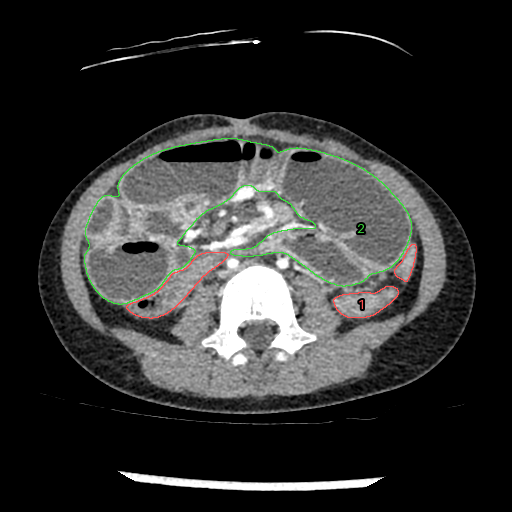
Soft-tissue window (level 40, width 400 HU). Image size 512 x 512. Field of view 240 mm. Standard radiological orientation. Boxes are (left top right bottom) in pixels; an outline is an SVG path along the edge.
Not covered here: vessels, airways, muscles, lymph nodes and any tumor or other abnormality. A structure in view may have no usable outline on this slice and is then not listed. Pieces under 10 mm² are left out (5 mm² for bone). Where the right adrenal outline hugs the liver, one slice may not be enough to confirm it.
Transverse CT slice, female, 5 years old, with intravenous contrast.
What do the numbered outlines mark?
1: large intestine
2: small intestine
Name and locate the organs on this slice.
- Small intestine: outline M221 138L266 144L278 152L296 147L316 150L363 168L390 190L409 215L411 232L403 253L391 267L372 273L359 283L345 286L322 279L282 252L233 255L231 250L251 248L273 232L315 227L274 191H258L244 185L229 199L203 213L185 232L177 243L189 246L195 252L157 289L122 304L103 298L91 284L84 263V254L89 246L85 227L97 201L104 195L117 196V185L122 175L143 158L174 146Z
- Large intestine: outline M205 252H225L228 255L221 263L204 275L170 311L158 317L149 318L135 315L126 308L128 304L156 292L172 273L182 270L197 255Z; outline M385 286H393L397 288L398 294L389 304L373 315L366 317H347L341 314L334 305L333 299L339 295L358 292L374 293Z; outline M411 244H415L416 246L415 258L410 275L407 281H404L395 275L394 269L402 260L407 249Z
- Bones: outline M253 267L281 275L288 288L297 325L314 335V340L304 343L292 353L271 346L280 332V326L265 317L244 320L237 327L236 333L245 342V346L228 358L219 354L214 347L203 345V340L220 327L222 290L230 280Z; (233 354 246 364); (277 352 285 359)
- Skin surface: outline M270 112L310 116L353 132L408 167L446 203L465 233L475 271L473 304L458 340L433 368L405 385L345 403L289 413L223 415L186 411L132 397L100 381L63 346L42 303L38 281L40 253L56 212L70 192L98 165L166 122L198 114L246 117Z